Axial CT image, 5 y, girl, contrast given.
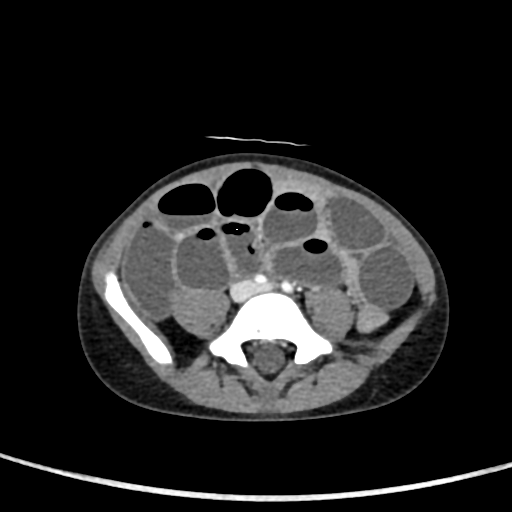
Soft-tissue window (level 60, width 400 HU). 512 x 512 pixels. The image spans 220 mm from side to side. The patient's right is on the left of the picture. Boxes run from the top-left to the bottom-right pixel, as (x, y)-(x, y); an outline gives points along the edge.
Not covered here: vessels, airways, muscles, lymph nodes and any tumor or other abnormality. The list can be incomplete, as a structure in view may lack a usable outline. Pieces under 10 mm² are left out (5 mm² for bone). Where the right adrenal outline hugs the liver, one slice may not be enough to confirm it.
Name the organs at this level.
Small intestine and large intestine.
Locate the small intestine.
Outline (243, 167) (258, 167) (280, 180) (338, 192) (368, 206) (395, 235) (411, 261) (414, 286) (407, 301) (395, 309) (360, 306) (346, 292) (346, 284) (307, 287) (255, 273) (220, 291) (181, 290) (175, 295) (165, 318) (152, 320) (145, 316) (126, 292) (121, 276) (124, 250) (137, 223) (151, 204) (170, 187) (183, 182) (212, 181).
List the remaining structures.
- Large intestine: outline (363, 308) (371, 308) (382, 312) (388, 315) (389, 319) (387, 322) (376, 329) (365, 334) (361, 334) (356, 329) (356, 319) (358, 311)
- Bones: outline (109, 273) (112, 273) (115, 276) (123, 297) (131, 310) (165, 346) (171, 358) (169, 363) (160, 363) (156, 361) (148, 352) (137, 332) (107, 301) (105, 297) (107, 285) (106, 276); outline (274, 293) (284, 295) (293, 301) (308, 325) (328, 341) (331, 351) (321, 353) (306, 363) (297, 364) (294, 361) (297, 346) (292, 341) (283, 338) (248, 339) (240, 344) (246, 366) (230, 363) (211, 351) (210, 344) (228, 329) (250, 298)
- Skin surface: outline (228, 153) (285, 154) (339, 172) (384, 199) (423, 237) (445, 279) (448, 324) (435, 364) (415, 388) (390, 403) (356, 413) (306, 420) (234, 422) (185, 417) (140, 407) (114, 393) (97, 376) (82, 348) (77, 324) (80, 279) (92, 246) (104, 230) (151, 187) (195, 162)